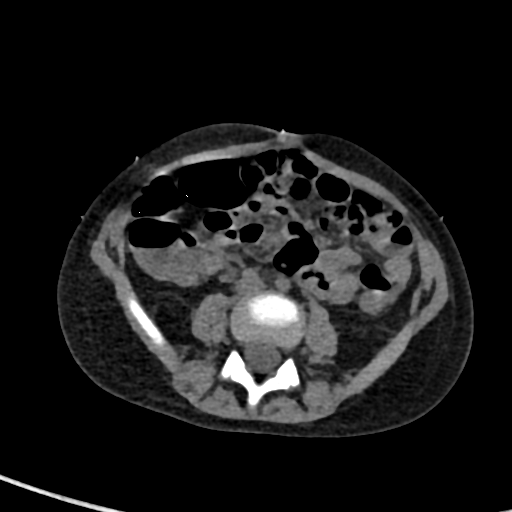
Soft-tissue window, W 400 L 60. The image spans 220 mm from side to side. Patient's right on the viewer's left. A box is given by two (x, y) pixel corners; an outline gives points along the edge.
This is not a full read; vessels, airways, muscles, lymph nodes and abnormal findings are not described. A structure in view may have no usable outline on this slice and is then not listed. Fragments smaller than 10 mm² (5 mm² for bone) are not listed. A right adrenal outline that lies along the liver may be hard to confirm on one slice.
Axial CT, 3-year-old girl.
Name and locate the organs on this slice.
The large intestine is at outline (138, 218) (176, 222) (194, 233) (204, 248) (221, 257) (220, 270) (204, 283) (189, 287) (153, 280) (135, 262) (126, 242) (126, 229); (358, 263)-(397, 316). Small intestine: outline (272, 147) (303, 151) (322, 170) (373, 193) (401, 214) (415, 241) (410, 276) (402, 291) (383, 267) (386, 257) (361, 237) (348, 241) (350, 249) (363, 260) (347, 267) (358, 277) (357, 295) (348, 302) (334, 302) (307, 293) (270, 263) (258, 261) (242, 252) (219, 253) (209, 249) (195, 232) (178, 221) (146, 216) (132, 219) (128, 215) (128, 207) (137, 191) (165, 170). Bones: outline (130, 300) (133, 300) (138, 305) (157, 330) (161, 337) (160, 343) (157, 343) (149, 335) (134, 315) (130, 308); outline (234, 351) (241, 358) (245, 370) (257, 386) (261, 386) (269, 379) (273, 378) (278, 369) (289, 359) (293, 362) (295, 367) (298, 383) (296, 385) (290, 385) (287, 388) (271, 389) (265, 392) (254, 404) (251, 404) (249, 402) (248, 390) (238, 381) (229, 376) (224, 377) (222, 375) (222, 370) (226, 361); (250, 296)-(296, 323). The skin surface is at outline (218, 123) (246, 123) (294, 133) (330, 134) (353, 142) (398, 172) (440, 216) (457, 246) (467, 274) (473, 306) (473, 333) (466, 362) (457, 380) (425, 414) (392, 429) (347, 437) (292, 437) (214, 430) (117, 397) (96, 384) (75, 361) (60, 326) (57, 284) (64, 254) (80, 219) (100, 191) (139, 156) (181, 133).